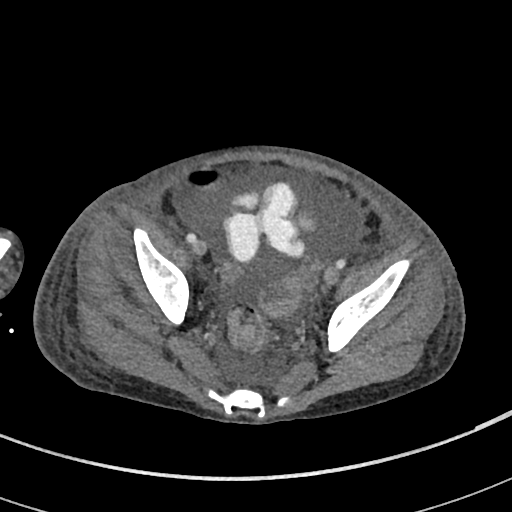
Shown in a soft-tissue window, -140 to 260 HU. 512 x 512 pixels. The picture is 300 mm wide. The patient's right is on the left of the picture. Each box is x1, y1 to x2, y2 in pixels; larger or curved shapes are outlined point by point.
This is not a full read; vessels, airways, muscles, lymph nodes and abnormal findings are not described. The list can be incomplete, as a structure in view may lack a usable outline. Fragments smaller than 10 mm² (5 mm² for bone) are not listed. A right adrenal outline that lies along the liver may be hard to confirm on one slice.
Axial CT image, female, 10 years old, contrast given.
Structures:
| Organ or tissue | Where |
|---|---|
| Large bowel | outline [208, 167, 217, 168, 219, 170, 219, 177, 214, 183, 203, 186, 197, 186, 192, 185, 186, 181, 185, 176, 190, 170]; outline [306, 258, 310, 259, 309, 269, 316, 278, 316, 286, 305, 296, 299, 309, 292, 317, 278, 319, 267, 316, 258, 305, 258, 293, 261, 286, 266, 282, 287, 274] |
| Gonad | outline [225, 261, 238, 264, 242, 268, 243, 276, 240, 280, 231, 283, 224, 283, 221, 280, 219, 271, 220, 266] |
| Small bowel | outline [279, 180, 284, 181, 299, 199, 311, 206, 316, 215, 316, 232, 301, 237, 306, 245, 303, 257, 289, 257, 263, 241, 254, 261, 242, 263, 234, 260, 226, 247, 222, 227, 223, 219, 234, 208, 233, 196, 245, 191, 260, 193] |
| Rectum | outline [241, 301, 248, 301, 257, 309, 267, 329, 267, 346, 263, 351, 258, 353, 248, 354, 237, 351, 231, 346, 228, 340, 228, 310, 233, 304] |
| Bone | x1=0 y1=238 x2=10 y2=257; outline [136, 229, 143, 230, 154, 248, 171, 262, 186, 279, 188, 302, 184, 317, 178, 324, 165, 315, 147, 288, 136, 253, 134, 242, 134, 231]; outline [210, 390, 222, 398, 229, 396, 237, 390, 249, 390, 255, 392, 261, 397, 261, 405, 263, 407, 264, 414, 261, 417, 258, 415, 261, 410, 258, 406, 249, 408, 240, 407, 237, 405, 232, 405, 230, 407, 231, 412, 227, 413, 224, 405, 209, 395]; x1=278 y1=398 x2=287 y2=405; outline [402, 260, 408, 262, 407, 269, 388, 302, 344, 346, 337, 351, 331, 351, 328, 347, 328, 325, 336, 308, 342, 302, 373, 283, 390, 266] |
| Body surface (skin) | outline [1, 228, 12, 232, 20, 241, 23, 249, 23, 266, 20, 275, 13, 287, 1, 297]; outline [241, 145, 298, 148, 343, 162, 384, 186, 430, 227, 457, 271, 465, 308, 461, 346, 442, 377, 402, 397, 349, 413, 267, 425, 243, 425, 212, 421, 85, 388, 45, 357, 33, 329, 36, 292, 50, 258, 76, 218, 104, 192, 168, 162, 207, 150] |